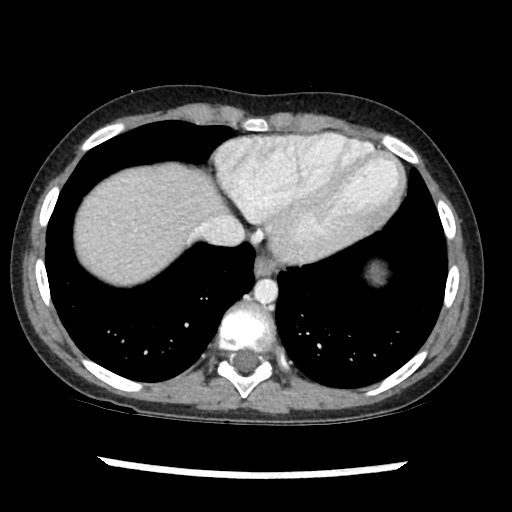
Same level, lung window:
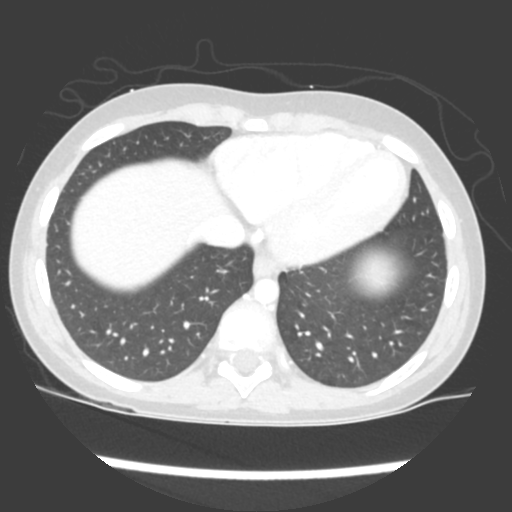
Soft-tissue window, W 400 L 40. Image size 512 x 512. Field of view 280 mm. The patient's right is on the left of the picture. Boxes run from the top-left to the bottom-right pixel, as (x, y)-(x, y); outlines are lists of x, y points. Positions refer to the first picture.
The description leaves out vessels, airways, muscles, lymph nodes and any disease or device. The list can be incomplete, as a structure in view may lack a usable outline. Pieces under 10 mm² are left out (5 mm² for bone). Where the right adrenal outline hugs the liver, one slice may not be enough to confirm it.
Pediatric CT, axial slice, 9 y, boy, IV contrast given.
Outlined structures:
[{"structure": "vertebral canal", "location": ["(232, 349)-(258, 371)"]},
{"structure": "right lung", "location": ["outline (168, 120) (196, 126) (225, 126) (231, 133) (199, 161) (167, 157) (125, 165) (98, 179) (81, 196) (71, 218) (71, 251) (76, 264) (102, 286) (126, 292) (155, 280) (197, 244) (222, 248) (248, 244) (253, 250) (253, 284) (222, 313) (213, 336) (190, 365) (172, 377) (143, 381) (121, 375) (89, 357) (64, 326) (50, 292) (46, 270) (46, 233) (62, 189) (80, 161) (93, 148) (141, 126)"]},
{"structure": "left lung", "location": ["outline (413, 169) (431, 197) (445, 243) (447, 274) (435, 322) (417, 350) (388, 375) (358, 387) (325, 385) (309, 377) (294, 362) (282, 341) (276, 322) (280, 295) (278, 276) (281, 272) (323, 262) (379, 234) (407, 198) with a hole (370, 251) (383, 251) (396, 260) (398, 276) (387, 292) (367, 294) (353, 278) (357, 262)"]},
{"structure": "heart", "location": ["outline (323, 131) (367, 140) (396, 157) (405, 173) (403, 197) (392, 215) (365, 237) (313, 261) (283, 263) (268, 251) (264, 228) (250, 223) (222, 191) (214, 174) (211, 156) (223, 142) (239, 136) (258, 133) (310, 135)"]},
{"structure": "esophagus", "location": ["(254, 254)-(277, 277)"]},
{"structure": "liver", "location": ["outline (165, 162) (186, 164) (204, 172) (215, 184) (229, 212) (212, 215) (200, 222) (176, 256) (146, 279) (117, 285) (100, 278) (80, 262) (76, 253) (74, 223) (80, 207) (93, 189) (110, 176)"]},
{"structure": "spleen", "location": ["(366, 261)-(387, 284)"]},
{"structure": "bone", "location": ["(35, 260)-(49, 303)", "outline (53, 188) (57, 188) (58, 190) (57, 198) (49, 218) (46, 223) (42, 225) (39, 220) (41, 207) (45, 197)", "outline (116, 124) (120, 124) (122, 128) (114, 135) (87, 149) (83, 148) (85, 142) (93, 134) (103, 128)", "outline (84, 361) (94, 363) (118, 376) (139, 384) (140, 387) (136, 391) (126, 391) (118, 389) (106, 383) (93, 374) (85, 366)", "outline (223, 361) (230, 365) (234, 371) (242, 377) (251, 376) (256, 369) (266, 361) (271, 367) (271, 373) (268, 377) (258, 382) (245, 397) (242, 397) (235, 385) (229, 379) (218, 372) (219, 365)", "(220, 310)-(268, 349)", "(246, 120)-(266, 130)", "outline (422, 352) (425, 352) (425, 357) (422, 362) (407, 377) (379, 393) (368, 393) (372, 390) (377, 389) (389, 376)", "outline (387, 136) (394, 138) (406, 145) (414, 153) (417, 158) (417, 161) (408, 161) (389, 149) (384, 143) (384, 139)", "(438, 201)-(455, 237)", "(445, 266)-(458, 306)"]},
{"structure": "body surface (skin)", "location": ["outline (176, 84) (212, 86) (254, 94) (350, 94) (396, 110) (433, 141) (467, 195) (483, 256) (483, 295) (475, 330) (456, 366) (437, 387) (398, 411) (370, 419) (319, 425) (244, 425) (184, 421) (136, 413) (77, 392) (46, 366) (20, 325) (10, 284) (12, 241) (26, 193) (51, 151) (93, 110) (129, 92)"]}]